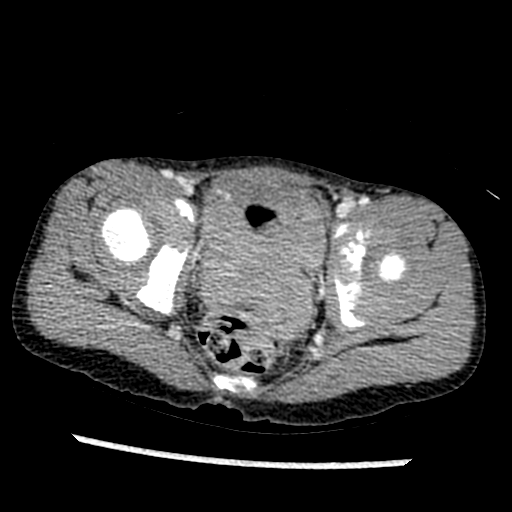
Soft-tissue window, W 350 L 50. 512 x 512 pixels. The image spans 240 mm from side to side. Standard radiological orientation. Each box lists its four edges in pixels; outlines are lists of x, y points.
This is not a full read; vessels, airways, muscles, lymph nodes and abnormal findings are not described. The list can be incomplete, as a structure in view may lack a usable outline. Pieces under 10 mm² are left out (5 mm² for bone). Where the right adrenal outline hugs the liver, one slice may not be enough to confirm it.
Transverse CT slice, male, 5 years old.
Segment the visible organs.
- Large intestine: outline (260, 202) (264, 202) (271, 205) (279, 215) (279, 221) (277, 225) (269, 231) (259, 231) (253, 228) (246, 222) (244, 218) (245, 208) (251, 204); 1.8 cm²
- Rectum: outline (247, 308) (262, 310) (273, 318) (280, 327) (285, 342) (279, 362) (271, 369) (257, 374) (234, 373) (216, 367) (205, 357) (197, 342) (198, 328) (206, 320) (224, 312); 10.2 cm²
- Right femoral head: outline (123, 209) (131, 210) (138, 216) (146, 235) (145, 252) (140, 257) (132, 260) (123, 260) (113, 256) (108, 250) (102, 234) (106, 219) (112, 213); 4.0 cm²
- Left femoral head: outline (389, 253) (395, 253) (400, 255) (406, 262) (406, 270) (401, 278) (397, 281) (389, 281) (382, 277) (379, 272) (379, 262) (381, 258); 1.4 cm²
- Other bones: outline (165, 245) (172, 249) (176, 249) (179, 253) (187, 250) (175, 282) (171, 299) (172, 305) (167, 313) (146, 305) (137, 297) (137, 293) (147, 284) (149, 278) (148, 273) (152, 261); left=175, top=200, right=193, bottom=221; left=214, top=376, right=255, bottom=391; outline (336, 279) (344, 286) (352, 282) (355, 282) (359, 285) (359, 291) (354, 295) (355, 298) (352, 301) (354, 304) (353, 308) (349, 311) (357, 320) (363, 322) (362, 325) (350, 327) (342, 322) (340, 313) (340, 303) (338, 299) (338, 293) (336, 291); left=336, top=225, right=346, bottom=236; outline (359, 231) (363, 236) (361, 244) (364, 247) (365, 252) (361, 257) (359, 270) (350, 270) (352, 264) (349, 261) (345, 260) (347, 256) (345, 253) (342, 253) (342, 249) (346, 247) (352, 253) (353, 252) (353, 250) (348, 244) (350, 242) (356, 245) (360, 243) (360, 241) (356, 237) (356, 234)
- Skin surface: outline (240, 155) (294, 160) (350, 178) (404, 188) (441, 207) (468, 239) (483, 279) (485, 338) (479, 361) (467, 380) (447, 394) (376, 415) (332, 425) (292, 427) (250, 421) (223, 407) (186, 409) (124, 393) (49, 363) (21, 343) (12, 322) (16, 279) (36, 222) (50, 196) (65, 180) (92, 164) (112, 158) (149, 156) (195, 160)